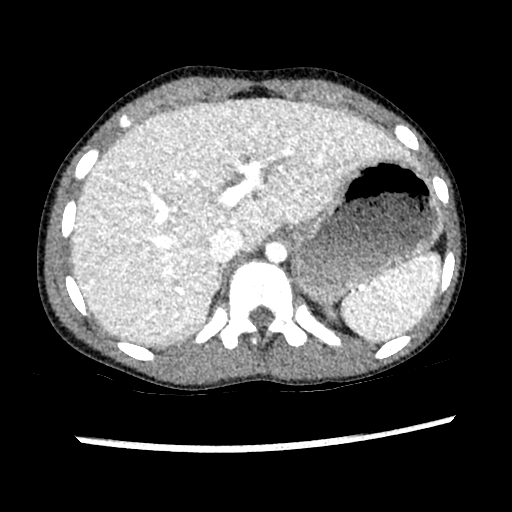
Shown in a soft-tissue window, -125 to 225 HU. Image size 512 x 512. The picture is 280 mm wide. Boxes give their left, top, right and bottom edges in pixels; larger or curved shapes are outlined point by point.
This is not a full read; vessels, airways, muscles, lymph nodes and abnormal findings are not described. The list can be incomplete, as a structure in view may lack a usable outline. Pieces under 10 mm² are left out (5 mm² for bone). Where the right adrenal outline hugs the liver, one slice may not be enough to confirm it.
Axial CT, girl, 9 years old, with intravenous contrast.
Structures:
Vertebral canal at outline (257, 306) (267, 306) (275, 312) (275, 318) (273, 321) (264, 328) (258, 327) (253, 324) (247, 316) (248, 312). The liver is at outline (250, 98) (297, 100) (357, 115) (401, 142) (417, 159) (422, 170) (406, 161) (391, 158) (364, 163) (339, 185) (315, 215) (294, 224) (274, 227) (246, 250) (241, 248) (243, 235) (237, 228) (219, 229) (210, 241) (210, 254) (216, 270) (215, 284) (200, 329) (185, 341) (171, 346) (141, 345) (113, 336) (98, 322) (84, 300) (73, 263) (75, 218) (82, 188) (92, 167) (120, 135) (152, 116) (191, 104); area 139.6 cm². Spleen at outline (430, 251) (436, 252) (440, 259) (439, 288) (435, 301) (413, 327) (388, 339) (371, 341) (345, 323) (340, 312) (340, 302) (345, 296) (365, 289) (377, 276); area 17.0 cm². Stomach: outline (379, 160) (408, 164) (429, 181) (444, 215) (441, 234) (422, 253) (376, 274) (333, 303) (325, 305) (313, 301) (298, 289) (291, 276) (294, 243) (351, 174); area 42.0 cm². Right adrenal at left=218, top=271, right=221, bottom=289. The left kidney is at left=322, top=306, right=337, bottom=321. The bone is at outline (72, 201) (76, 206) (74, 224) (69, 234) (64, 236) (61, 229) (63, 211) (67, 204); outline (68, 276) (74, 280) (79, 289) (84, 301) (86, 312) (85, 314) (83, 314) (74, 305) (67, 292) (65, 281); outline (90, 150) (95, 150) (97, 152) (97, 158) (90, 170) (82, 178) (79, 178) (75, 174) (77, 163) (82, 156); outline (120, 342) (127, 342) (139, 345) (149, 351) (153, 355) (153, 357) (150, 360) (139, 360) (133, 358) (118, 347) (118, 344); left=120, top=115, right=130, bottom=126; outline (252, 261) (274, 265) (284, 273) (291, 291) (291, 319) (303, 331) (306, 340) (301, 345) (291, 345) (282, 332) (270, 330) (268, 328) (275, 319) (275, 313) (269, 307) (259, 304) (248, 312) (248, 319) (255, 326) (255, 330) (241, 332) (234, 347) (228, 348) (224, 345) (220, 329) (205, 341) (198, 343) (195, 340) (197, 335) (218, 308) (224, 310) (227, 319) (230, 319) (231, 281) (238, 268); outline (301, 305) (304, 305) (306, 307) (309, 313) (316, 321) (339, 338) (339, 345) (331, 345) (326, 343) (311, 332) (303, 328) (298, 323) (295, 319) (295, 315) (296, 310); outline (400, 336) (409, 337) (409, 341) (400, 350) (384, 358) (376, 357) (377, 352) (386, 342); outline (397, 126) (404, 126) (412, 132) (418, 143) (417, 149) (407, 147) (397, 137) (395, 133); left=432, top=177, right=448, bottom=203; outline (450, 252) (454, 259) (454, 269) (448, 286) (444, 290) (442, 290) (441, 273) (446, 256). The body surface (skin) is at outline (185, 66) (245, 70) (314, 67) (332, 70) (381, 94) (425, 132) (455, 180) (466, 236) (465, 268) (455, 305) (442, 329) (426, 347) (400, 365) (356, 382) (319, 385) (252, 382) (184, 391) (154, 385) (103, 365) (73, 348) (58, 334) (42, 305) (36, 267) (40, 220) (54, 176) (77, 141) (115, 101) (144, 82).